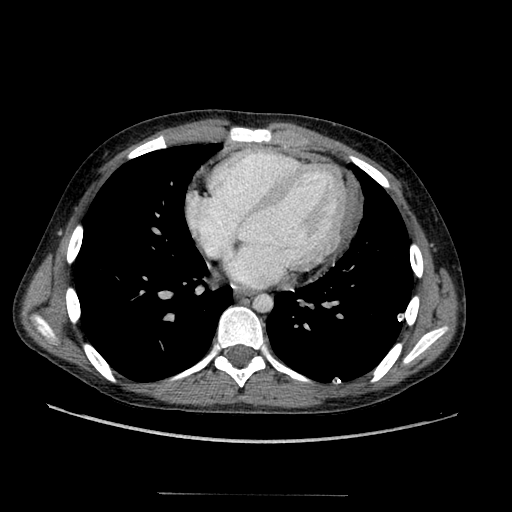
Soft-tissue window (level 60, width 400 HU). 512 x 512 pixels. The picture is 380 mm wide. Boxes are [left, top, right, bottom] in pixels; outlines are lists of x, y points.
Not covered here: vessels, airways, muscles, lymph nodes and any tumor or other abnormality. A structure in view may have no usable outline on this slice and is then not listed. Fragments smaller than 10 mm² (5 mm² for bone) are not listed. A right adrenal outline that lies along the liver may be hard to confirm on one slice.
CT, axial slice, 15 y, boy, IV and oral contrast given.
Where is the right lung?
Outline 193,144 216,144 219,147 194,171 183,198 183,217 190,241 207,270 192,293 200,296 207,290 214,292 229,287 231,302 219,314 209,346 192,365 160,379 137,381 115,369 104,358 82,325 74,270 84,239 84,223 96,195 122,165 151,152 with a hole 151,225 162,234 154,234 149,229 with a hole 141,289 145,289 146,292 129,302 128,300 with a hole 160,289 171,289 176,295 171,300 160,300 155,295 with a hole 174,310 174,322 161,321 166,311 with a hole 158,339 162,341 165,352 161,350.
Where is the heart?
Outline 253,146 329,162 343,171 350,190 350,209 345,227 326,258 313,269 263,290 233,281 207,257 190,230 185,209 188,193 202,175 228,156.
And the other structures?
- Spinal canal: outline 238,344 247,346 251,349 252,352 252,356 249,362 241,366 232,363 228,357 228,352 230,348
- Left lung: outline 355,167 384,190 403,221 409,243 407,252 412,283 405,308 395,315 401,325 399,332 379,361 351,379 342,380 335,375 329,381 319,381 293,369 276,354 266,323 274,309 274,299 281,292 294,294 326,275 358,234 364,219 366,197 354,172 with a hole 353,263 356,266 351,271 342,271 with a hole 297,296 311,301 316,307 313,310 301,308 295,300 with a hole 326,299 339,299 342,303 328,310 319,305 with a hole 338,311 344,315 342,320 333,315 with a hole 305,321 312,329 310,332 301,325
- Esophagus: outline 236,286 248,288 251,290 253,294 251,296 242,296 239,299 237,299 234,295 234,288
- Bones: [36, 317, 53, 336]; outline 69,289 72,289 74,291 79,303 79,316 75,321 71,320 66,305 66,293; outline 77,227 80,227 82,230 81,243 75,257 69,262 67,260 67,248 72,234; outline 86,345 89,345 93,348 105,361 114,380 108,379 93,365 85,352 84,347; outline 160,136 164,140 164,147 147,151 135,157 129,157 129,154 137,147 154,140; outline 217,345 219,346 219,348 215,350 215,354 202,368 188,375 173,378 195,366 206,358 211,354 215,346; outline 219,356 223,356 236,369 246,368 252,359 256,356 261,357 265,366 261,369 254,371 246,379 243,385 240,386 227,372 219,369 215,365 215,360; outline 237,307 248,309 259,321 262,339 261,344 267,353 281,365 304,377 306,381 293,378 287,373 278,370 268,359 261,346 256,349 243,343 236,343 225,347 221,346 218,340 220,320 228,309; outline 234,128 245,128 252,131 259,129 267,130 269,132 270,138 267,141 234,140 231,137 231,132; outline 351,156 375,168 387,180 388,185 386,187 379,183 366,171 357,165 352,160; outline 397,344 401,345 401,349 397,358 390,368 379,379 373,381 372,380 376,368; outline 440,328 445,329 433,342 410,361 406,363 404,362 404,359 424,335; outline 415,297 417,297 419,301 418,310 414,321 411,324 409,324 406,320 405,312 408,305; outline 413,245 415,245 418,248 422,256 423,269 420,276 418,276 415,273 410,262 410,248
- Skin surface: outline 192,110 295,114 335,122 381,140 409,165 447,228 461,268 465,292 465,324 461,340 438,371 387,401 354,411 326,415 209,415 141,409 114,401 65,373 22,340 14,325 14,298 48,223 78,168 101,144 122,130 158,116